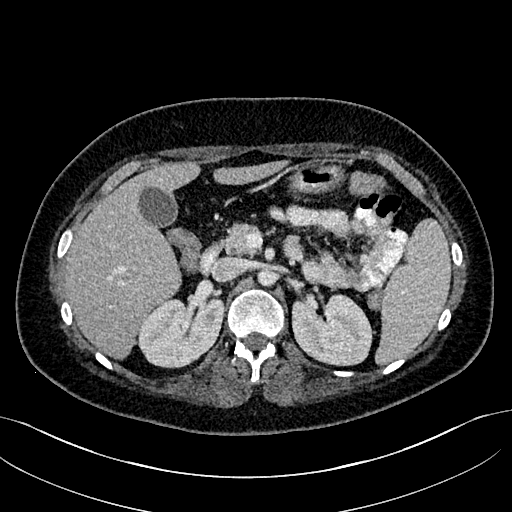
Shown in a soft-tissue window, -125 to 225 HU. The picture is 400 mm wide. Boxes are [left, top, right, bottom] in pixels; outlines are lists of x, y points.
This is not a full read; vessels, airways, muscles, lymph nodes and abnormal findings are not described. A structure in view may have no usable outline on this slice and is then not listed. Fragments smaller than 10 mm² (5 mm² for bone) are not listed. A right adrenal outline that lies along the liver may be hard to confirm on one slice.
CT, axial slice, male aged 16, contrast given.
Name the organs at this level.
Liver, gallbladder, right kidney, large intestine, duodenum, pancreas, spinal canal, small intestine, stomach, left kidney and spleen.
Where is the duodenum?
Outline 219,239 222,239 224,241 223,248 218,253 216,260 206,277 200,272 200,259 202,253 211,243.
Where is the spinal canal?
At [248, 332, 266, 350].
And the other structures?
- Liver: outline 175,163 195,163 199,173 171,191 153,183 141,185 135,194 134,212 141,221 163,235 176,260 181,282 171,297 143,319 128,354 117,359 98,349 76,323 67,283 72,242 87,215 116,188 142,172; outline 279,160 288,160 288,163 286,166 278,171 255,181 242,184 227,184 220,183 214,179 214,170 216,168 251,167
- Gallbladder: [135, 185, 177, 227]
- Right kidney: outline 174,299 185,306 179,326 183,338 189,335 195,316 213,299 222,302 221,322 215,341 199,357 180,367 159,366 145,357 138,337 148,316 161,305
- Large intestine: outline 176,226 185,228 195,234 202,245 202,247 199,250 198,272 195,275 183,275 179,264 181,256 180,248 170,243 166,238 166,231; [349, 170, 386, 195]; [366, 287, 383, 310]
- Pancreas: [226, 222, 258, 254]
- Small intestine: outline 373,192 394,192 403,198 401,208 393,217 393,223 408,236 399,262 382,285 363,292 351,287 336,289 309,283 302,275 300,265 283,254 282,242 286,235 299,236 309,259 317,260 317,250 326,248 339,264 356,272 361,269 361,254 368,253 372,241 364,235 345,240 321,225 286,225 273,219 267,212 268,207 276,205 284,210 288,203 316,209 334,207 346,211 351,220 359,198
- Stomach: [289, 164, 345, 194]
- Left kidney: outline 335,294 345,295 356,303 365,314 371,328 369,351 361,362 354,365 332,365 319,361 306,353 294,337 291,317 294,302 297,300 304,302 328,324 330,318 327,305
- Spleen: outline 426,218 439,224 447,242 451,268 447,296 427,336 404,355 379,364 375,355 382,335 384,292 392,274 405,260 412,233
- Bones: [58, 230, 71, 256]; [61, 303, 72, 324]; [96, 353, 111, 368]; [228, 290, 283, 337]; outline 237,341 243,344 245,349 251,352 252,358 254,360 256,360 259,357 260,352 264,350 269,343 272,344 274,347 274,354 272,356 267,357 260,363 259,376 254,381 252,381 251,363 244,357 240,357 234,352; [335, 372, 351, 376]; [384, 360, 403, 373]; [438, 310, 450, 329]; [452, 244, 462, 264]
- Skin surface: outline 205,98 329,98 368,106 408,126 453,169 477,211 493,266 493,312 489,332 475,358 460,373 414,399 350,423 312,431 222,437 198,435 101,411 67,393 30,362 16,325 16,285 30,229 52,183 95,138 119,122 160,106